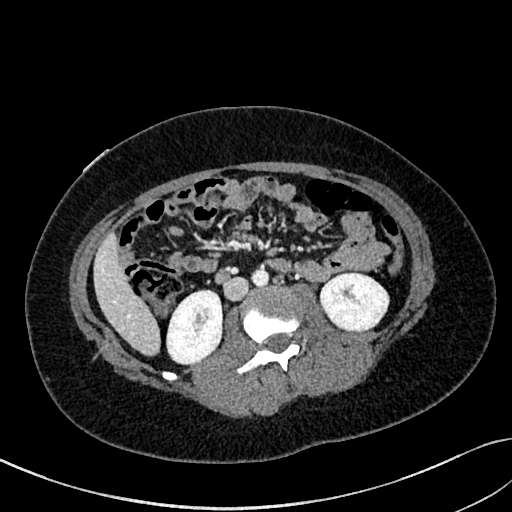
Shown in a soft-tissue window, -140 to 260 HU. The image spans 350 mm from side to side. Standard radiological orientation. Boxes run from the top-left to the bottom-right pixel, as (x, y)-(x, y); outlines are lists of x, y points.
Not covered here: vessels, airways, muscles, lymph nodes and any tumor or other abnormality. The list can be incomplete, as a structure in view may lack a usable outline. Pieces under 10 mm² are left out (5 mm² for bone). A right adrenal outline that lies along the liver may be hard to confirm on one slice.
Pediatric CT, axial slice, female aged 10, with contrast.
Anatomy:
Liver: outline (111, 233) (114, 236) (117, 263) (127, 287) (147, 308) (157, 324) (160, 345) (154, 355) (144, 355) (126, 341) (107, 320) (100, 306) (94, 286) (94, 261) (101, 244). Small bowel: outline (255, 175) (273, 175) (280, 182) (292, 184) (300, 198) (314, 212) (325, 217) (325, 222) (314, 231) (308, 231) (294, 220) (283, 201) (262, 193) (244, 211) (233, 208) (220, 210) (208, 227) (196, 225) (183, 213) (164, 215) (157, 224) (147, 225) (138, 231) (132, 252) (160, 262) (170, 253) (213, 258) (218, 261) (215, 270) (211, 273) (202, 270) (177, 273) (139, 266) (124, 276) (117, 252) (117, 235) (123, 224) (144, 206) (205, 178) (222, 176) (244, 181); (167, 225)-(184, 236); (238, 214)-(252, 230); outline (348, 213) (367, 214) (374, 226) (376, 238) (386, 243) (391, 249) (384, 261) (373, 269) (368, 271) (345, 269) (318, 282) (306, 279) (299, 272) (276, 269) (264, 260) (280, 258) (301, 263) (322, 262) (342, 244) (345, 235) (341, 227) (341, 220). Large bowel at outline (140, 268) (171, 274) (184, 283) (185, 289) (176, 297) (177, 300) (175, 305) (167, 319) (158, 319) (149, 306) (132, 291) (128, 281) (131, 275); outline (314, 178) (345, 184) (367, 194) (372, 200) (373, 209) (367, 212) (341, 210) (331, 215) (326, 215) (320, 212) (309, 203) (303, 192) (304, 185); outline (386, 213) (390, 214) (398, 223) (404, 244) (403, 264) (400, 273) (396, 277) (390, 276) (386, 269) (386, 266) (392, 261) (393, 253) (396, 249) (396, 246) (386, 237) (380, 221) (381, 216). The right kidney is at outline (203, 289) (212, 290) (219, 296) (222, 312) (221, 338) (215, 349) (203, 359) (191, 364) (179, 364) (171, 358) (166, 349) (170, 318) (177, 305) (185, 297). The vertebral canal is at outline (280, 332) (284, 332) (289, 336) (290, 338) (287, 346) (280, 353) (266, 349) (263, 346) (264, 341) (269, 336). Left kidney: outline (347, 272) (359, 272) (373, 278) (389, 294) (389, 305) (384, 316) (368, 330) (348, 332) (340, 329) (327, 316) (320, 303) (319, 295) (324, 284) (334, 276). Bone at (163, 372)-(176, 379); outline (291, 344) (296, 344) (299, 347) (299, 349) (296, 354) (288, 358) (287, 368) (285, 370) (277, 361) (269, 361) (264, 364) (260, 363) (241, 373) (238, 372) (238, 369) (250, 361) (259, 351) (267, 350) (279, 354) (283, 352); outline (252, 309) (257, 310) (261, 315) (268, 318) (277, 318) (285, 322) (294, 319) (297, 322) (297, 326) (290, 332) (272, 333) (263, 339) (260, 343) (257, 342) (248, 334) (244, 328) (244, 319) (249, 311). The body surface (skin) is at outline (224, 106) (296, 108) (351, 124) (401, 154) (455, 201) (473, 227) (489, 260) (495, 284) (495, 316) (482, 357) (448, 396) (422, 413) (379, 431) (252, 463) (186, 463) (133, 453) (86, 433) (55, 404) (36, 368) (24, 311) (28, 270) (50, 216) (83, 170) (107, 149) (169, 118).